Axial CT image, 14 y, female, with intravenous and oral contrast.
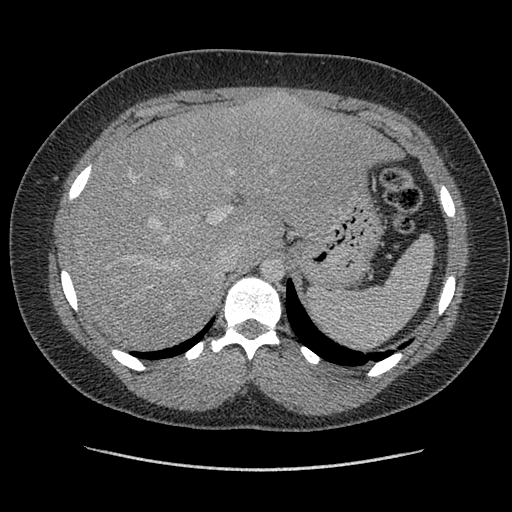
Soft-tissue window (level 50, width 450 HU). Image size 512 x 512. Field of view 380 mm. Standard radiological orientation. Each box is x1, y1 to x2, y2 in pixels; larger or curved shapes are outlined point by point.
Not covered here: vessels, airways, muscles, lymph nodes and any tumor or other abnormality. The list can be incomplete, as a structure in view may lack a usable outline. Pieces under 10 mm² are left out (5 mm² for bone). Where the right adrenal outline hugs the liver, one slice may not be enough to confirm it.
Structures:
Vertebral canal at x1=243 y1=320 x2=260 y2=337. Right lung: outline [197, 334, 201, 334, 200, 339, 188, 349, 176, 355, 172, 355, 169, 357, 159, 357, 157, 359, 148, 359, 140, 356, 140, 353, 157, 352, 159, 350, 165, 350, 167, 348, 179, 346, 183, 342, 190, 340]. Left lung: outline [289, 283, 293, 285, 297, 299, 305, 313, 313, 325, 324, 336, 344, 348, 353, 352, 360, 352, 365, 356, 367, 354, 378, 353, 385, 353, 386, 355, 381, 359, 368, 358, 364, 363, 359, 365, 342, 365, 321, 357, 300, 340, 290, 324, 286, 312, 286, 289]. Liver at outline [274, 92, 356, 118, 397, 144, 403, 154, 372, 165, 362, 181, 353, 186, 315, 228, 288, 238, 253, 266, 231, 273, 213, 312, 189, 336, 166, 347, 141, 351, 121, 349, 106, 341, 84, 315, 69, 262, 72, 221, 100, 162, 123, 139, 151, 123, 185, 112, 240, 105]. The spleen is at outline [423, 233, 433, 238, 429, 283, 414, 315, 398, 331, 377, 347, 361, 349, 338, 341, 321, 328, 308, 305, 309, 286, 343, 292, 380, 286, 408, 246]. The stomach is at outline [359, 188, 370, 195, 379, 215, 381, 232, 375, 250, 356, 283, 342, 288, 312, 283, 300, 268, 295, 250, 302, 241, 324, 226]. The large bowel is at x1=379 y1=167 x2=421 y2=233. Bone: outline [63, 271, 68, 274, 72, 282, 76, 295, 76, 309, 70, 304, 63, 291, 61, 281, 61, 274]; outline [88, 166, 90, 167, 90, 173, 83, 189, 78, 195, 70, 198, 69, 191, 72, 184, 80, 173]; outline [114, 350, 118, 350, 132, 356, 137, 359, 144, 368, 141, 370, 137, 370, 124, 365, 114, 357, 112, 353]; outline [200, 342, 203, 345, 201, 352, 197, 357, 189, 359, 186, 356, 186, 353]; outline [246, 278, 260, 279, 270, 285, 277, 294, 280, 307, 278, 320, 273, 327, 269, 328, 275, 332, 278, 342, 264, 343, 258, 346, 251, 358, 248, 357, 245, 349, 239, 343, 229, 343, 218, 351, 214, 351, 211, 345, 213, 340, 217, 341, 222, 338, 226, 334, 226, 330, 230, 328, 249, 340, 269, 331, 267, 325, 254, 318, 248, 318, 232, 326, 228, 325, 224, 315, 228, 292, 237, 282]; x1=301 y1=347 x2=318 y2=363; outline [398, 353, 401, 355, 401, 357, 396, 364, 388, 370, 376, 376, 370, 376, 368, 374, 370, 370, 378, 362]; outline [449, 277, 452, 277, 454, 279, 454, 292, 449, 303, 445, 309, 440, 313, 438, 304, 443, 288]; x1=440 y1=186 x2=454 y2=215. The body surface (skin) is at outline [209, 48, 336, 54, 379, 62, 430, 87, 451, 107, 470, 133, 493, 178, 509, 225, 510, 280, 495, 325, 482, 347, 448, 385, 430, 398, 376, 421, 330, 431, 278, 433, 257, 429, 205, 431, 174, 427, 140, 419, 87, 397, 51, 365, 36, 345, 20, 313, 10, 269, 10, 217, 29, 163, 61, 121, 90, 93, 119, 72, 157, 56].